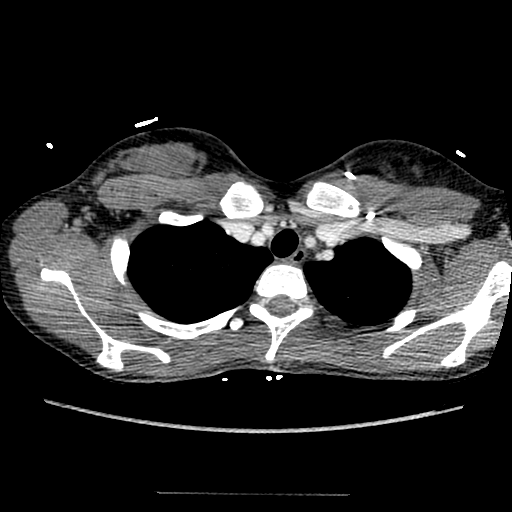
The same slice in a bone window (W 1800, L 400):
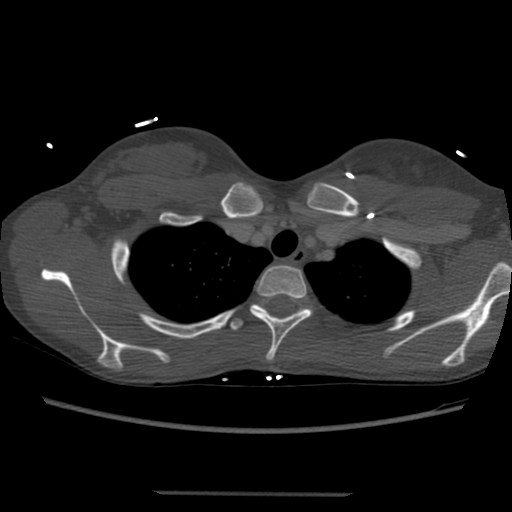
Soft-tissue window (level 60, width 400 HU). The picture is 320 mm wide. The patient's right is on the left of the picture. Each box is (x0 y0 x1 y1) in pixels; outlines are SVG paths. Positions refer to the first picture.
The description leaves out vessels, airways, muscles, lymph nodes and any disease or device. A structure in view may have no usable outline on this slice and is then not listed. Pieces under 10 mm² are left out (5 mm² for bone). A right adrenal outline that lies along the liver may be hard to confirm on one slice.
Pediatric CT, axial slice, 16 y, girl, with intravenous and oral contrast.
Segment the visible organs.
[{"structure": "spinal canal", "location": ["(268 295 293 315)"]},
{"structure": "right lung", "location": ["outline M199 222L214 224L240 244L264 248L271 255V260L255 278L245 300L210 317L183 323L160 314L149 304L134 286L128 264L132 245L145 232L159 226L184 228Z"]},
{"structure": "left lung", "location": ["outline M361 238L379 243L409 271L407 298L397 312L378 323H355L328 309L314 292L304 272L308 263L330 262L338 248Z"]},
{"structure": "esophagus", "location": ["(290 248 306 264)"]},
{"structure": "right breast", "location": ["outline M170 128L197 130L219 139L232 151L233 165L226 171L198 176L130 173L110 177L98 188L86 185L89 168L111 147L138 134Z"]},
{"structure": "left breast", "location": ["outline M377 140H399L427 148L454 164L459 171V178L444 185L415 186L387 181L352 169L346 161V155L362 144Z"]},
{"structure": "skeleton", "location": ["outline M43 268L62 270L69 276L74 291L84 311L91 320L111 338L136 346L158 348L168 355L169 361L163 362L156 355L148 351L125 349L120 352V360L123 366L119 370L101 364L97 360L103 347L100 335L91 322L82 314L72 293L64 284L53 280L46 281L42 279L40 273Z", "(110 239 129 283)", "outline M234 309H236L225 324L219 329L202 333L193 338H177L156 331L144 323L139 315L140 312L148 313L159 320L180 325H190L208 320L219 314Z", "(159 211 202 225)", "(220 182 263 218)", "(230 319 242 330)", "outline M262 301V306L269 314L279 318L291 315L301 307H310L312 310V313L309 317L294 326L284 336L277 347L273 359L271 360H268L265 357L271 345L272 335L270 329L264 321L257 318L250 312V306L252 304L261 305Z", "(256 265 306 300)", "(306 182 359 217)", "outline M384 236L394 242L406 245L414 249L419 254L421 260L419 267L413 269L394 255L384 245L382 241V238Z", "outline M500 261L510 266L509 290L506 295L499 297L492 304L488 318V321L491 322L484 325L471 338L465 349V358L461 363L453 366L440 365L441 361L462 342L466 329L460 321L429 329L406 341L387 357H384V350L388 346L424 326L462 310L464 306L473 300L491 269Z", "outline M410 309L415 310V312L412 320L409 323L396 331L387 330L394 324L395 318L397 316L402 312Z"]},
{"structure": "outer skin contour", "location": ["outline M151 127L194 128L207 132L225 143L253 171L274 180H291L307 174L366 142L405 140L450 158L495 188L502 195L510 214L511 283L510 299L485 365L475 374L454 381H388L300 373L270 375L253 369H240L182 382L129 385L97 377L43 342L13 315L1 297V223L29 199L71 181L116 142Z"]}]